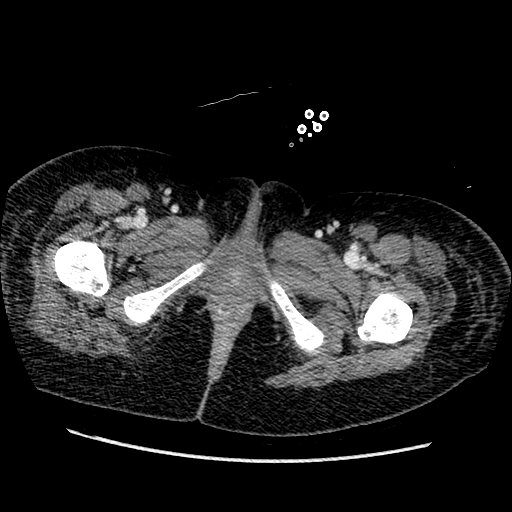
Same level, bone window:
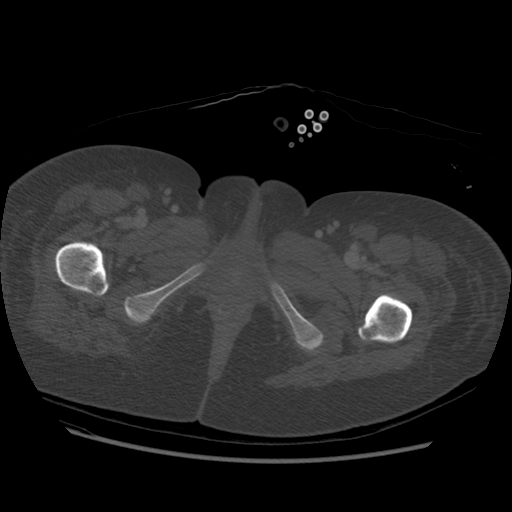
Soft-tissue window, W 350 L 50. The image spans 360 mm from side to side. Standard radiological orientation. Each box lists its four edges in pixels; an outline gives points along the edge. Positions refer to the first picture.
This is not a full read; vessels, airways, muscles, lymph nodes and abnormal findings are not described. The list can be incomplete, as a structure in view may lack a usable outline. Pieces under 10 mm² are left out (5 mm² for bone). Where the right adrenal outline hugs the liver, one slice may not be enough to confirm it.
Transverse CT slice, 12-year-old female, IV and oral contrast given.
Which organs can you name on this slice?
Upper right femur, rectum and upper left femur.
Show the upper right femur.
At left=55, top=242, right=107, bottom=295; area 10.9 cm².
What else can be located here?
Rectum: left=218, top=312, right=235, bottom=332; area 1.5 cm²
Upper left femur: left=357, top=294, right=411, bottom=342; area 9.5 cm²
Remaining bones: outline (197, 264) (201, 265) (200, 273) (168, 295) (156, 307) (148, 319) (142, 322) (136, 322) (126, 314) (124, 309) (124, 301) (128, 296) (133, 297) (137, 294) (158, 288) (170, 282) (193, 265); outline (274, 283) (276, 283) (284, 291) (284, 293) (296, 310) (321, 332) (323, 335) (322, 342) (317, 347) (312, 350) (308, 350) (302, 347) (296, 341) (292, 326) (273, 295) (272, 284)
Body surface (skin): outline (107, 145) (146, 148) (173, 156) (186, 163) (205, 186) (232, 176) (261, 182) (275, 181) (290, 186) (310, 202) (344, 192) (390, 192) (433, 200) (463, 214) (487, 233) (511, 269) (509, 298) (487, 362) (479, 372) (419, 409) (382, 423) (311, 437) (241, 435) (195, 421) (166, 421) (81, 405) (43, 391) (32, 379) (20, 354) (1, 295) (1, 216) (10, 189) (27, 172) (62, 154)